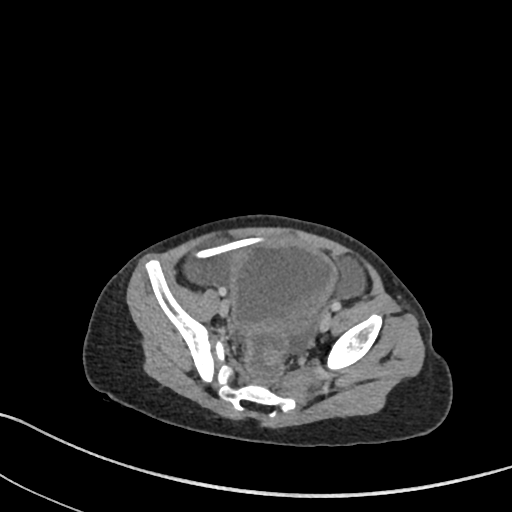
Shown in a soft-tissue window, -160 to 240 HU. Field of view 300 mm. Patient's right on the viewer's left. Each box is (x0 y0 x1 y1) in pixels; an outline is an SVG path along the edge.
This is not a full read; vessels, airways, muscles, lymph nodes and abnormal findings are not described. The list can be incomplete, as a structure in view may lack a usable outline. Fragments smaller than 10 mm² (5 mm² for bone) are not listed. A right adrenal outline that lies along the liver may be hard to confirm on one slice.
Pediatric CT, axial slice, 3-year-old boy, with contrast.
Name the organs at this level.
Small bowel, bladder, large bowel and rectum.
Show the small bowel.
Outline M218 235L227 236L229 241L198 250L195 254L198 258L204 259L228 250L236 249L237 250L232 256L229 264L228 285L208 286L188 282L182 275L181 271L182 262L186 254L197 244Z; outline M342 254L351 255L357 259L365 274L366 289L364 293L358 297L350 299H338L334 295V290L340 279V271L333 258Z.
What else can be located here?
- Bladder: outline M286 235L298 237L332 261L338 271L335 286L322 306L307 317L255 326L237 324L231 316V265L234 256L244 248Z
- Large bowel: outline M266 325L279 326L287 333L290 341V347L287 353L280 357L269 358L254 355L247 350L244 342L246 334L255 328Z
- Rectum: outline M245 353L255 357L266 359H278L284 357L286 360V365L281 375L275 381H265L256 379L252 377L246 369L244 362Z
- Bone: outline M148 264L153 267L155 273L165 284L177 304L206 330L209 349L213 360V375L209 380L201 376L186 341L162 308L150 280L147 269Z; (216 345 223 357); outline M224 367L228 370V374L224 383L226 387H229L232 390L237 391L248 386H257L267 390L279 398L291 400L293 402V406L289 409H285L280 403H262L252 399H242L239 403V406L236 407L231 400L227 401L223 399L219 393L222 384L218 378V374Z; outline M373 315H376L380 318L381 324L377 335L367 351L349 365L340 368L330 367L328 364V357L336 342L351 328Z
- Body surface (skin): outline M251 214L286 216L339 230L373 251L403 283L423 310L434 344L451 375V404L436 428L415 439L382 445L307 449L280 447L225 439L168 425L129 406L124 408L109 402L91 385L84 371L83 345L92 311L107 283L138 253L157 242L207 222Z